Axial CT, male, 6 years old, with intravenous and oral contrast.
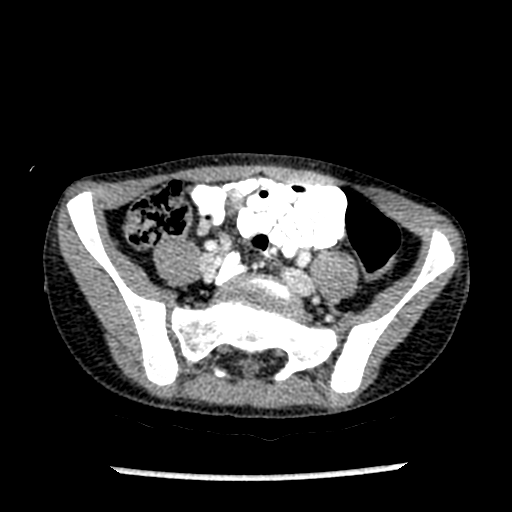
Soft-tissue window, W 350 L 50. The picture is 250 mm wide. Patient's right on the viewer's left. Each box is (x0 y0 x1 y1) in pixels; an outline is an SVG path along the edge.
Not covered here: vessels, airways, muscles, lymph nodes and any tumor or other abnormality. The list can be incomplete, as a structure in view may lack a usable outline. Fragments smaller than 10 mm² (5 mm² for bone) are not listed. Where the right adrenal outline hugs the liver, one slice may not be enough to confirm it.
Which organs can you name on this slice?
Small bowel and large bowel.
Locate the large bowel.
Outline M173 179L182 180L187 188L191 220L189 229L183 236L164 235L160 237L157 243L148 250L131 247L126 242L124 232L130 204L142 194Z; (256 188 269 199); outline M353 199L364 200L374 205L395 221L401 231V244L393 258L383 270L372 276L368 275L362 268L356 252L346 236L345 209Z.
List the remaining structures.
Small bowel: outline M248 177L295 185L339 187L344 195L341 236L333 246L312 250L295 263L247 271L215 285L232 240L221 229L208 234L200 232L191 190L196 184Z
Bone: outline M84 192L91 194L95 223L103 249L121 280L136 295L162 303L165 307L166 335L177 363L175 378L171 383L159 385L148 378L132 315L114 280L87 250L74 227L67 204Z; outline M240 305L273 313L307 328L332 330L336 345L320 363L296 370L282 380L275 378L286 366L289 357L285 350L278 347L249 350L221 343L198 360L188 359L183 354L180 340L172 329L175 308L204 312L215 306Z; (255 280 288 297); outline M435 230L446 237L454 257L453 263L418 290L396 312L371 349L358 387L347 392L336 391L331 386L332 375L352 328L381 318L411 289L426 261Z
Body surface (skin): outline M227 152L295 155L338 164L423 196L454 217L463 231L468 249L467 298L452 338L421 376L393 395L347 413L299 420L256 421L212 418L147 407L108 391L81 370L56 331L44 291V240L50 216L62 193L76 180L92 174Z